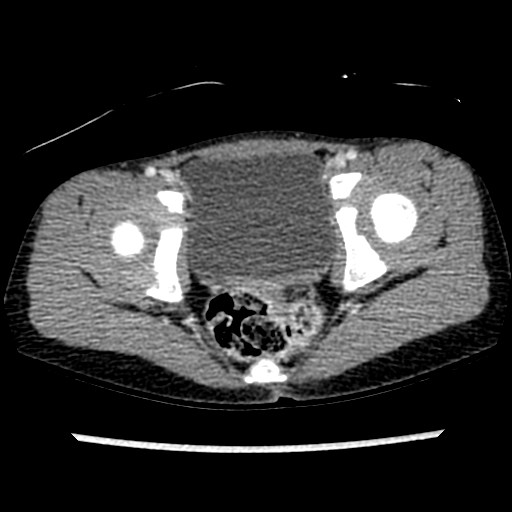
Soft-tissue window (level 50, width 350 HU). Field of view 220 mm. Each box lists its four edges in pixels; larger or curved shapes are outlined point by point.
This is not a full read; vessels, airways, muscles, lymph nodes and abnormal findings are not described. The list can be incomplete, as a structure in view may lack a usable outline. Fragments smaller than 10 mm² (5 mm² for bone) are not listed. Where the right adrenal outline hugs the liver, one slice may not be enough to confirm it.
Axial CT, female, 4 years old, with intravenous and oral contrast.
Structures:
- Head of the right femur: left=108, top=220, right=144, bottom=257
- Bladder: outline (297, 154) (315, 155) (323, 166) (325, 196) (333, 230) (333, 250) (326, 270) (311, 279) (260, 271) (230, 283) (210, 281) (196, 275) (189, 253) (190, 195) (182, 178) (184, 165) (204, 157) (245, 160)
- Rectum: outline (253, 280) (295, 280) (315, 287) (323, 318) (318, 332) (304, 349) (281, 358) (247, 361) (222, 350) (211, 339) (205, 326) (204, 311) (212, 293) (219, 287)
- Upper left femur: left=370, top=192, right=415, bottom=240
- Remaining bones: left=146, top=227, right=182, bottom=301; left=157, top=191, right=183, bottom=212; left=245, top=360, right=286, bottom=382; left=330, top=173, right=361, bottom=198; outline (345, 206) (355, 208) (357, 211) (354, 220) (356, 233) (364, 237) (386, 267) (385, 271) (379, 276) (351, 290) (347, 289) (343, 282) (346, 266) (346, 250) (342, 232) (336, 218) (336, 213)
- Body surface (skin): outline (258, 130) (412, 138) (444, 148) (471, 165) (484, 182) (510, 243) (510, 303) (492, 343) (466, 359) (378, 389) (328, 399) (257, 405) (195, 403) (142, 393) (49, 365) (30, 357) (20, 348) (2, 302) (2, 291) (32, 216) (57, 186) (97, 166) (156, 154) (217, 136)